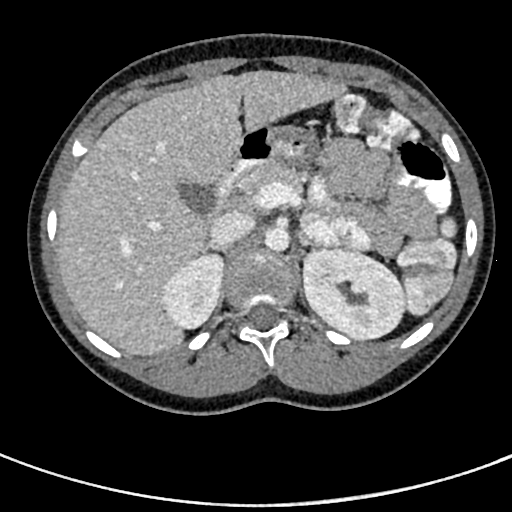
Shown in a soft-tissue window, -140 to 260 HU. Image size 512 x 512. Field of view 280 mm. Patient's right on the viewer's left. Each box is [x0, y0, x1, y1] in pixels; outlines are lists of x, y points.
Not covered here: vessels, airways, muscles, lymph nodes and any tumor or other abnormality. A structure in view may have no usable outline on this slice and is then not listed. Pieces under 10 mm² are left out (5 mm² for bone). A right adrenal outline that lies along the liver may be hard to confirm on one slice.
Pediatric CT, axial slice, male, 13 years old, with contrast.
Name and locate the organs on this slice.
Liver: outline 258,70 304,75 341,84 347,90 330,100 250,128 246,128 242,113 239,116 242,132 231,157 213,181 181,178 175,182 174,192 179,204 207,222 204,250 181,265 161,290 165,313 170,322 182,331 183,338 170,349 152,355 137,356 121,351 81,317 64,286 58,262 57,230 66,188 96,140 127,111 152,98 216,76. The right kidney is at outline 208,252 216,253 222,261 223,272 217,303 211,314 201,324 189,329 179,327 168,315 164,302 164,289 172,277 184,266. The gallbladder is at [176, 180, 217, 216]. Duodenum at outline 261,125 269,125 270,127 270,148 274,161 259,165 242,175 235,182 231,190 224,208 225,212 221,215 213,216 219,205 214,184 233,158 244,134. The pancreas is at outline 266,164 282,165 292,170 299,178 303,191 299,193 280,181 271,181 259,188 252,197 256,205 270,210 270,215 258,216 227,209 228,201 236,183 250,172. The spinal canal is at [248, 302, 278, 330]. Stomach: [271, 124, 318, 165]. The small intestine is at outline 336,136 357,138 366,147 380,148 391,155 402,140 420,141 437,150 445,162 451,184 451,203 447,212 438,218 437,237 411,236 390,261 375,252 301,244 299,229 304,192 322,142. Left kidney: outline 315,250 358,252 382,263 395,275 404,293 405,305 392,331 375,339 356,340 329,324 310,307 304,293 302,272 306,254. Large intestine: outline 345,94 359,94 380,109 391,108 401,112 421,133 421,139 402,138 394,151 389,153 381,147 369,146 366,138 361,134 340,130 332,118 331,107 336,99; outline 445,215 453,217 458,223 457,234 451,241 457,252 453,285 438,304 425,315 417,316 407,310 407,294 402,279 403,268 395,262 395,259 413,239 438,238 441,234 440,218. Bones at [47, 210, 56, 239]; [72, 141, 86, 156]; outline 89,331 110,345 119,353 119,356 116,357 110,355 96,347 89,340 86,334; [189, 333, 208, 349]; outline 284,321 286,323 288,332 284,337 278,339 273,346 272,365 270,365 266,361 262,351 255,343 244,340 240,337 240,332 245,327 254,329 259,332 267,332; [250, 295, 273, 304]; [326, 331, 349, 344]; outline 429,322 432,324 432,328 423,338 412,345 404,348 401,347 402,343 407,338 423,325; [442, 134, 459, 161]; [466, 220, 477, 255]. Skin surface at outline 244,32 306,34 345,40 368,46 396,60 422,81 459,123 477,151 489,180 495,211 495,243 491,268 477,306 451,344 423,373 398,391 360,407 320,411 268,402 215,415 184,415 145,405 97,377 64,344 44,314 34,289 26,243 32,193 54,145 90,95 115,72 143,56 184,42.